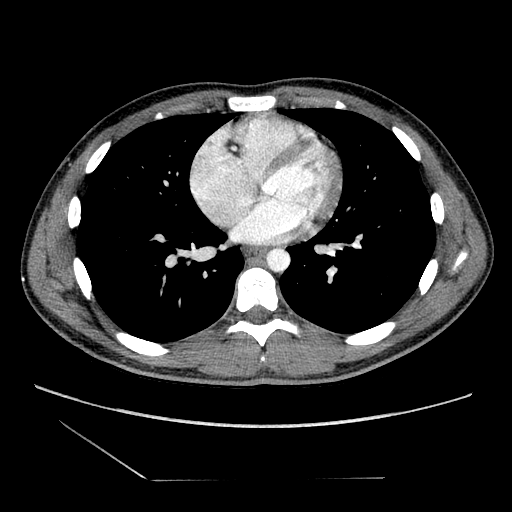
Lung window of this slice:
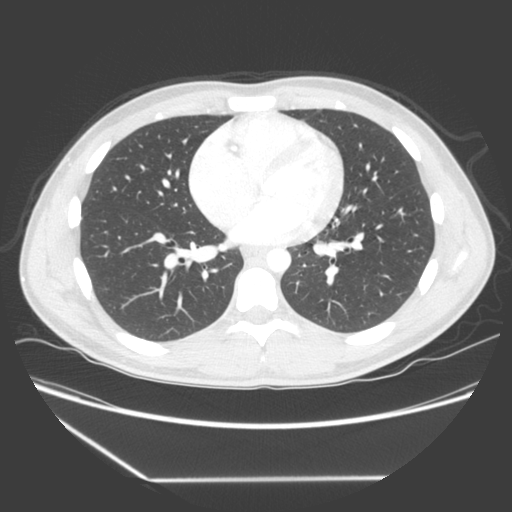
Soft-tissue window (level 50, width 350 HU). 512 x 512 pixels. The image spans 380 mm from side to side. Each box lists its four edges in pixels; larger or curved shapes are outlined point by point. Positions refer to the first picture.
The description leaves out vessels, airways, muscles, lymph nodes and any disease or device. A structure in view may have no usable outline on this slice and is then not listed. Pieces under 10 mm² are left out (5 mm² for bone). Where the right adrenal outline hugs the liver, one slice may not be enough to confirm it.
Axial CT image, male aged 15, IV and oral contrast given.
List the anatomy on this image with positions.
Spinal canal at left=247, top=306, right=268, bottom=323. Right lung: outline (197, 114) (231, 116) (197, 148) (187, 177) (195, 205) (225, 238) (216, 245) (197, 246) (191, 241) (187, 249) (175, 246) (163, 264) (171, 270) (182, 259) (188, 267) (193, 262) (207, 262) (219, 252) (237, 248) (243, 266) (235, 277) (225, 310) (212, 323) (178, 339) (152, 341) (123, 329) (98, 301) (80, 255) (82, 201) (93, 172) (120, 140) (146, 124) (173, 116) with a hole (163, 179) (170, 183) (168, 188) (161, 182) with a hole (157, 232) (169, 241) (163, 244) (149, 242) with a hole (205, 269) (208, 276) (204, 279) (201, 273) with a hole (164, 273) (168, 278) (160, 297) (154, 290) (161, 285) with a hole (180, 295) (182, 297) (180, 309) (177, 307) (177, 298); 133.7 cm². Left lung at outline (311, 108) (354, 112) (388, 130) (415, 161) (429, 198) (435, 231) (433, 250) (413, 292) (380, 323) (350, 333) (328, 329) (303, 317) (290, 306) (280, 288) (280, 279) (292, 261) (288, 249) (316, 236) (332, 219) (337, 225) (339, 223) (334, 213) (342, 196) (344, 169) (338, 149) (323, 133) (285, 113) (287, 110) with a hole (348, 205) (356, 208) (345, 213) (343, 210) with a hole (360, 232) (364, 234) (360, 250) (345, 248) (334, 258) (319, 256) (313, 250) (317, 241) (350, 242) with a hole (332, 263) (338, 271) (329, 284) (325, 271); 115.3 cm². The heart is at outline (251, 112) (271, 112) (295, 120) (324, 136) (335, 148) (342, 172) (340, 196) (328, 221) (305, 241) (290, 245) (236, 243) (205, 215) (191, 193) (192, 162) (202, 144) (230, 120); 88.5 cm². Esophagus at left=245, top=246, right=265, bottom=258; 1.4 cm². Bones at left=67, top=197, right=80, bottom=227; outline (76, 258) (83, 264) (90, 281) (90, 290) (88, 298) (84, 295) (74, 273) (73, 264); outline (108, 142) (109, 146) (99, 163) (93, 170) (87, 172) (86, 166) (92, 155) (103, 144); outline (120, 333) (124, 333) (148, 342) (152, 342) (157, 344) (166, 351) (156, 356) (138, 353) (127, 347) (118, 339) (118, 334); left=229, top=96, right=275, bottom=111; outline (277, 318) (282, 321) (288, 322) (296, 330) (293, 332) (278, 328) (274, 330) (266, 338) (263, 345) (260, 345) (257, 340) (247, 332) (241, 330) (231, 331) (229, 329) (231, 326) (239, 321) (244, 321) (254, 325) (263, 325); left=236, top=268, right=277, bottom=311; left=336, top=101, right=343, bottom=107; outline (387, 322) (392, 323) (393, 327) (389, 333) (380, 340) (372, 344) (365, 345) (353, 345) (348, 343) (347, 340) (351, 336); outline (394, 127) (401, 130) (415, 144) (419, 152) (419, 159) (416, 159) (404, 146) (394, 133); outline (432, 260) (435, 260) (437, 264) (436, 274) (427, 290) (424, 293) (422, 293) (419, 286) (419, 282) (427, 265); left=430, top=194, right=444, bottom=223; left=455, top=253, right=466, bottom=265. Skin surface at outline (304, 77) (352, 82) (399, 104) (434, 133) (469, 182) (489, 226) (493, 260) (482, 287) (451, 324) (416, 349) (347, 379) (301, 387) (264, 385) (240, 389) (172, 383) (125, 373) (68, 342) (38, 315) (26, 297) (20, 273) (28, 226) (48, 181) (73, 146) (96, 123) (128, 102) (169, 86) (193, 82) (261, 84).